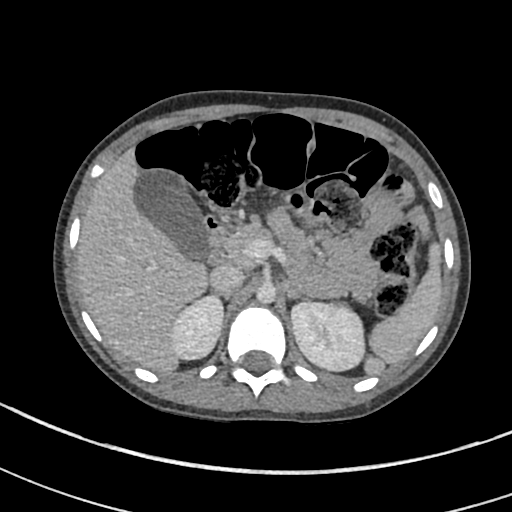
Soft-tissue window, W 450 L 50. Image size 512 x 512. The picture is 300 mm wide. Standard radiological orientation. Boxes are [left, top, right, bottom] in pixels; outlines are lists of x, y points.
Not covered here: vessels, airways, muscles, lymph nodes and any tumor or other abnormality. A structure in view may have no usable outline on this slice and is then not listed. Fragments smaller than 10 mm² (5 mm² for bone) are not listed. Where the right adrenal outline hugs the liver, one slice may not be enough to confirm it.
Axial CT, 10-year-old female, contrast given.
On this slice:
- Liver: outline 129,148 137,169 129,190 133,206 181,259 195,267 204,266 207,271 208,281 203,292 183,306 171,324 169,346 179,365 167,372 138,365 107,342 86,308 78,280 78,243 90,198 102,175; about 53.9 cm² on this slice
- Gallbladder: outline 150,169 172,172 186,185 201,214 209,240 210,255 204,264 195,265 182,257 134,203 133,183 141,172; about 15.6 cm² on this slice
- Large intestine: outline 274,111 300,114 365,132 380,140 389,150 388,170 363,203 367,217 349,236 339,236 325,225 302,226 291,212 286,198 280,192 265,187 245,193 228,209 214,209 177,172 163,167 140,169 134,159 133,145 159,130 212,118; outline 401,221 413,222 418,230 419,246 414,259 416,284 400,309 391,315 382,317 375,312 373,307 378,270 366,250 372,238 379,231; about 80.4 cm² on this slice
- Right kidney: outline 209,295 216,296 223,306 223,320 219,337 213,349 206,356 194,360 180,359 176,355 171,342 175,318 187,306; about 9.0 cm² on this slice
- Duodenum: outline 207,214 213,214 219,222 224,224 231,230 231,233 224,240 223,246 225,252 233,265 219,264 209,266 207,264 212,254 210,236 204,218; about 3.1 cm² on this slice
- Right adrenal gland: [208, 288, 231, 299]
- Pancreas: outline 251,223 258,223 267,227 270,229 273,236 270,238 257,237 250,240 245,245 243,249 244,252 250,258 255,260 256,265 252,271 248,272 241,269 231,259 226,250 225,242 234,232 243,226; [333, 300, 350, 307]; about 4.3 cm² on this slice
- Spinal canal: [243, 349, 271, 375]
- Small intestine: outline 390,170 404,176 413,186 414,197 401,211 405,214 417,204 423,206 430,225 428,241 422,244 418,224 411,219 392,222 373,234 364,252 375,268 376,279 369,303 365,306 350,299 353,293 350,290 344,297 319,299 296,289 282,268 288,255 277,241 274,230 266,223 267,212 283,205 297,228 327,229 334,236 347,239 370,218 365,202; about 30.3 cm² on this slice
- Left adrenal gland: [282, 279, 312, 300]
- Left kidney: outline 298,302 328,302 359,315 364,329 365,352 358,365 346,371 327,371 301,353 294,338 290,318 291,307; about 14.7 cm² on this slice
- Spleen: outline 434,241 439,244 441,252 441,300 431,324 415,346 400,360 388,363 375,375 366,374 363,363 370,352 368,335 371,328 397,314 409,301 427,269 428,246; about 14.5 cm² on this slice
- Skeleton: [69, 218, 79, 247]; [82, 312, 101, 340]; [92, 165, 103, 176]; [135, 368, 157, 382]; [200, 365, 216, 378]; [228, 307, 285, 363]; outline 238,368 245,370 254,377 262,376 272,369 280,370 287,381 280,379 275,382 270,382 266,384 256,395 252,388 246,382 238,381 236,379 233,373; [295, 366, 316, 381]; [354, 377, 377, 391]; [416, 327, 437, 354]; [428, 183, 442, 207]; [444, 239, 453, 267]
- Outer skin contour: outline 204,90 321,94 369,104 387,112 410,129 447,178 463,213 469,239 471,273 465,311 450,345 429,372 403,394 369,415 343,423 309,425 287,421 209,421 167,413 146,405 112,381 94,364 72,334 58,302 53,272 56,224 72,179 93,148 125,120 164,98